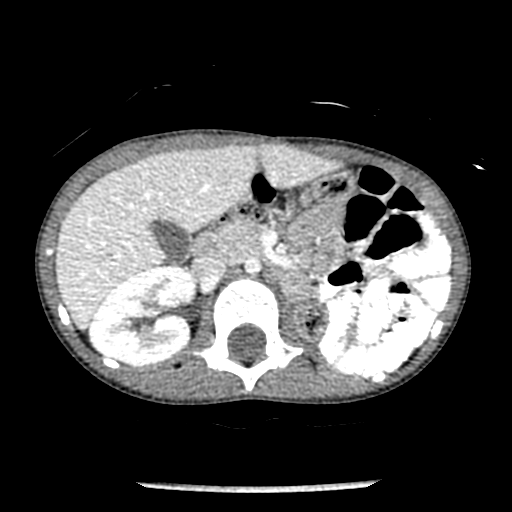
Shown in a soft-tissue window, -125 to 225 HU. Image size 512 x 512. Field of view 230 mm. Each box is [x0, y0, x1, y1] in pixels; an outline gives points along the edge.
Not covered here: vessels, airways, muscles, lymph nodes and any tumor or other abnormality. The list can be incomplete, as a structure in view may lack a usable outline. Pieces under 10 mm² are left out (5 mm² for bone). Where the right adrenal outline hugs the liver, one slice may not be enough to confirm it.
Axial CT image, female, 6 years old, IV and oral contrast given.
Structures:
[{"structure": "spinal canal", "location": ["[229, 325, 264, 355]"]},
{"structure": "liver", "location": ["outline 270,144 331,156 347,165 284,190 276,189 264,175 255,173 250,178 252,194 247,200 193,233 188,233 170,217 154,217 149,223 149,231 163,254 162,262 120,284 87,327 83,331 78,328 60,293 56,252 64,220 87,188 124,166 153,156"], "area": "about 42.3 cm² on this slice"},
{"structure": "gallbladder", "location": ["[150, 218, 188, 265]"], "area": "about 2.6 cm² on this slice"},
{"structure": "small intestine", "location": ["outline 360,166 375,166 390,174 429,214 447,246 448,287 437,317 401,363 379,372 350,374 329,362 320,347 327,330 329,311 320,296 318,257 260,225 260,220 276,213 344,200 355,185"], "area": "about 45.6 cm² on this slice"},
{"structure": "large intestine", "location": ["outline 338,172 351,172 356,179 355,187 344,199 325,202 309,201 297,209 267,221 251,219 222,230 216,226 216,220 224,213 241,206 251,197 253,194 252,177 256,173 262,174 274,190 285,190 296,184", "[294, 304, 328, 342]"], "area": "about 9.7 cm² on this slice"},
{"structure": "right kidney", "location": ["outline 159,267 182,268 195,283 195,292 189,302 161,308 163,315 172,315 187,324 188,340 184,346 171,357 143,364 129,364 98,350 91,340 90,329 98,308 131,277"], "area": "about 15.0 cm² on this slice"},
{"structure": "skeleton", "location": ["[58, 306, 69, 324]", "[104, 357, 118, 368]", "outline 247,279 263,285 273,294 278,310 279,336 288,346 302,350 284,367 278,366 265,371 250,390 246,389 237,374 209,367 201,355 214,344 214,310 220,294 230,283 with a hole 244,322 254,323 264,331 267,341 265,352 269,356 249,369 227,358 227,336 233,328", "[376, 374, 382, 379]", "[432, 321, 442, 335]"]},
{"structure": "outer skin contour", "location": ["outline 192,128 321,136 355,142 415,166 437,184 463,227 471,271 459,318 444,345 421,371 390,391 348,403 312,405 248,400 169,405 140,399 111,387 86,370 68,352 46,317 35,277 36,241 50,203 78,168 104,150 135,137"]}]